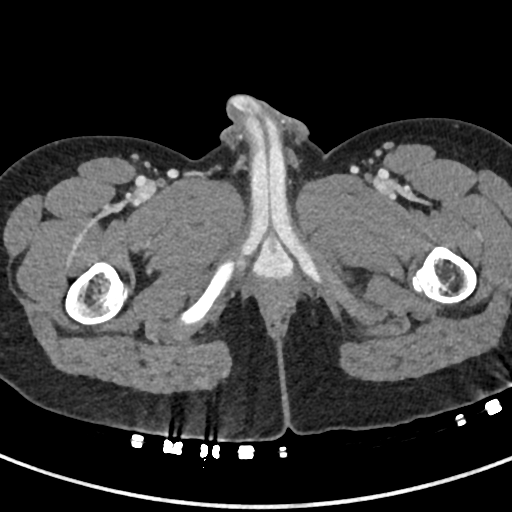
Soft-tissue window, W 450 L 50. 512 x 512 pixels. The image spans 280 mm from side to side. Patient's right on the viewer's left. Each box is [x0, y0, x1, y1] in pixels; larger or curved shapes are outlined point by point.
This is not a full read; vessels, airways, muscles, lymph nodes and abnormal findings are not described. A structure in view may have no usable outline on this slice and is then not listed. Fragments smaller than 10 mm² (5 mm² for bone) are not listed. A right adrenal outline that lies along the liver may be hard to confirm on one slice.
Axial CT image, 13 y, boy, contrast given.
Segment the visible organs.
Right proximal femur: outline 99,262 105,262 115,270 125,285 127,294 114,316 98,324 84,324 76,321 66,312 66,295 70,286 85,271; 8.5 cm². Left proximal femur: outline 436,246 452,251 466,261 475,272 476,285 474,289 460,301 453,303 437,301 424,295 413,286 416,272; 7.7 cm². The other bones are at outline 229,262 232,263 232,269 229,277 208,310 200,319 194,322 186,323 182,319 182,315 203,295 219,268. Skin surface at outline 241,95 262,100 298,120 316,142 326,147 381,124 430,117 475,124 510,140 510,387 467,405 422,413 392,426 365,430 338,428 305,435 288,429 273,440 257,441 229,436 164,437 77,419 34,404 1,380 1,170 50,142 96,134 140,138 188,156 198,156 218,140 226,124 230,101.